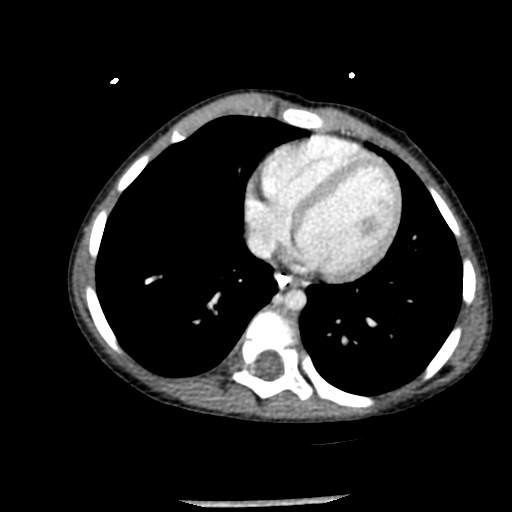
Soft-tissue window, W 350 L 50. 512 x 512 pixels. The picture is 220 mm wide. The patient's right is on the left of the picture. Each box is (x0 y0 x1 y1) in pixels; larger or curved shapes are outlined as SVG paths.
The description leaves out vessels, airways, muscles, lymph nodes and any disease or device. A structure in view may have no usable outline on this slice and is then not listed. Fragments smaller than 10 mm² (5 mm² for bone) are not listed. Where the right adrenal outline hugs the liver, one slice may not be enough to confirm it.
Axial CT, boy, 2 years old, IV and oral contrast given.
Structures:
Spinal canal: outline M265 350H273L277 352L283 360L282 375L277 379L269 382L257 377L252 369V364L255 357L260 352Z
Right lung: outline M226 116L269 118L291 128L290 139L275 145L255 161L243 188L241 239L249 253L271 269L275 292L249 318L231 348L213 366L191 375H164L133 357L108 322L96 282L100 245L108 219L120 197L143 170L171 146Z with a hole M153 273L165 275L145 286L142 279Z with a hole M218 289L224 291L218 304L219 314H205L202 322L194 327L190 320L202 312L205 302Z
Left lung: outline M384 154L400 160L418 178L451 232L461 262V298L449 332L414 377L387 391L363 395L341 389L320 374L304 345L300 317L308 303L306 290L309 286H337L360 279L386 257L394 242L402 219V187Z with a hole M366 315L378 322L375 329L363 320Z with a hole M342 333L354 338L358 344L350 343L344 348L339 342Z
Heart: outline M314 134L344 138L379 155L392 169L399 186V222L390 246L376 263L351 281H325L301 275L280 263L258 257L246 241L245 196L251 176L275 149Z
Esophagus: (276 267 294 290)
Skeleton: outline M89 288L95 294L103 316L114 336V343L116 349L113 348L105 340L94 322L87 301V290Z; (89 212 105 255); (118 156 147 189); (173 134 181 141); outline M266 312L277 315L289 329L291 341L283 348L294 350L297 355V371L311 389V393L305 399L288 388L273 395L262 397L252 388L233 377L236 373L245 370L254 377L272 382L284 374L283 358L275 349L268 348L260 351L249 363L245 361L243 356V346L247 340L251 339L246 336L249 327L260 314Z; (284 109 321 127); outline M307 357L309 358L313 368L318 375L329 385L348 394L367 398L370 401V403L365 406H349L339 404L331 399L322 397L318 393L314 383L303 366V362Z; outline M457 329L459 330V337L451 354L433 374L427 377L426 376L428 366L449 336Z; outline M432 190L442 199L447 206L457 224L458 233H455L453 231L444 218L432 195Z; (463 261 475 302)
Outer skin contour: outline M243 89L280 90L366 111L404 133L445 179L477 234L492 295V326L487 346L477 363L458 381L417 405L386 415L333 423H263L198 413L158 401L116 374L90 346L70 304L68 267L76 236L92 204L123 163L171 119L209 98Z